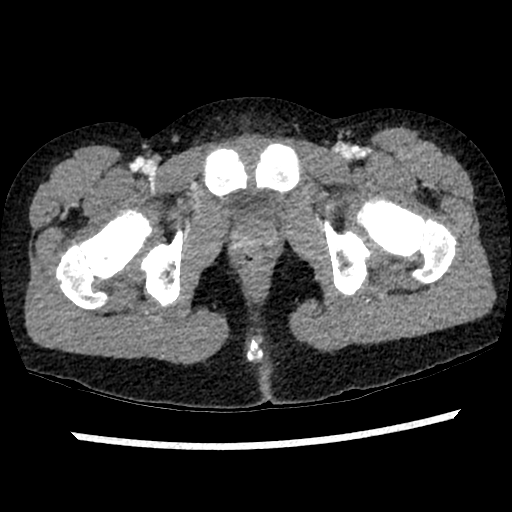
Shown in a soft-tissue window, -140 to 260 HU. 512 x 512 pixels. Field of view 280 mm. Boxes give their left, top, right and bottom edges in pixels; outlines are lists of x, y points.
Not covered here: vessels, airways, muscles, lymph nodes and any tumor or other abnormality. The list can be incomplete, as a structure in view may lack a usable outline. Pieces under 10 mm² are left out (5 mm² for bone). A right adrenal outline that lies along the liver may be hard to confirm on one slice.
Axial CT, 9-year-old girl, IV contrast given.
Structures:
- Urinary bladder: left=229, top=188, right=276, bottom=216; about 3.5 cm² on this slice
- Rectum: left=237, top=248, right=264, bottom=267; about 1.4 cm² on this slice
- Right proximal femur: outline (126, 209) (143, 214) (151, 224) (151, 232) (120, 270) (109, 277) (93, 280) (91, 289) (107, 294) (105, 303) (96, 309) (81, 307) (70, 300) (60, 288) (56, 278) (58, 264) (67, 251) (98, 233); about 14.6 cm² on this slice
- Left proximal femur: outline (375, 196) (381, 196) (426, 220) (439, 224) (453, 236) (456, 241) (455, 250) (441, 276) (429, 283) (415, 280) (411, 273) (424, 265) (424, 256) (421, 252) (416, 251) (409, 255) (394, 253) (380, 245) (364, 230) (358, 221) (358, 214) (362, 205); about 13.4 cm² on this slice
- Other bones: left=141, top=231, right=182, bottom=305; left=205, top=148, right=247, bottom=196; left=255, top=144, right=299, bottom=192; left=323, top=222, right=370, bottom=294
- Outer skin contour: outline (250, 96) (286, 100) (329, 116) (346, 116) (378, 108) (411, 110) (450, 124) (473, 142) (495, 173) (510, 219) (510, 293) (493, 341) (478, 351) (384, 387) (353, 391) (297, 406) (258, 406) (231, 412) (130, 403) (33, 372) (18, 349) (1, 299) (1, 213) (12, 183) (25, 162) (50, 140) (87, 125) (121, 122) (145, 132) (154, 132) (202, 105)